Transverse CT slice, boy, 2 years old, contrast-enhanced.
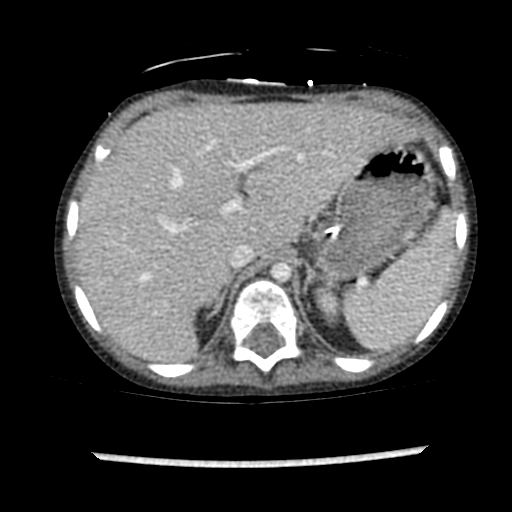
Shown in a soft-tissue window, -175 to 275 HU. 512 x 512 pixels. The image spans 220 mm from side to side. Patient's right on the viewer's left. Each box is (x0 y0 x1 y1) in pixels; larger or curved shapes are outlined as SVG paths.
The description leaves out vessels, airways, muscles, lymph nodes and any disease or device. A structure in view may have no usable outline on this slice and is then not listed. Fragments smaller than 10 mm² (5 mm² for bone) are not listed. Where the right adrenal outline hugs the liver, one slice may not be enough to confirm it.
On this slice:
Spinal canal: (249 324 281 355). Liver: outline M211 104L364 107L414 122L418 138L413 142H391L376 147L351 172L328 206L303 220L299 234L284 249L259 255L247 264L231 269L225 283L193 313L197 348L191 357L179 361L151 360L120 345L110 335L92 304L79 256L83 204L90 185L116 142L136 122L163 110Z. Spleen at outline M444 204L454 215V253L449 281L440 302L405 340L380 349L364 347L344 316V294L355 287L375 284L428 232Z. Stomach: outline M389 144L416 146L425 156L435 181L433 207L418 234L384 262L346 280L330 279L314 256L316 230L334 213L338 194L353 172L374 150Z. Right adrenal gland at outline M240 269L235 274L227 288L218 312L209 319H206L213 309L216 301L225 289V286L231 277L233 271Z. Left adrenal gland at (301 259 321 293). Left kidney: (313 288 338 327). Bones: (67 202 78 236); (75 286 100 330); (95 145 109 160); (150 363 192 376); outline M255 282H268L280 288L287 297L296 319L294 337L299 353L293 357L278 359L266 371L250 359L238 360L234 357L237 346L232 327L235 306L243 290Z with a hole M260 322L273 324L285 339V345L267 358H262L241 344L250 330Z; (335 358 371 372); outline M444 302L446 308L437 325L424 338L419 341H416L418 335L428 321L429 317L437 307Z; (439 147 455 178); (455 214 466 248). The skin surface is at outline M197 78L383 86L415 97L440 120L457 144L469 171L476 202L477 249L475 268L464 303L448 331L425 356L388 379L354 389L275 397H206L155 391L136 385L111 369L90 348L66 309L56 276L54 230L62 190L88 141L120 102L138 92Z.